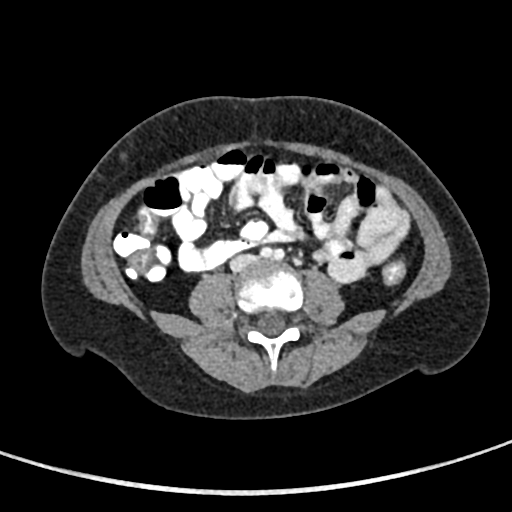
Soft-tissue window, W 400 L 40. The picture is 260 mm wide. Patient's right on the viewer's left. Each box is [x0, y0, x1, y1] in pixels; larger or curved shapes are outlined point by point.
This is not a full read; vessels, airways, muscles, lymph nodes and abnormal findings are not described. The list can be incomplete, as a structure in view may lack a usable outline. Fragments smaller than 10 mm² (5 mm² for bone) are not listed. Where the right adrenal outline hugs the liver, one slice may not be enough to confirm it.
Axial CT image, female, 5 years old, with contrast.
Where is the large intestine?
Outline 124,228 165,246 171,251 172,260 165,268 165,274 161,279 151,281 140,275 133,279 126,274 124,268 127,261 112,246 115,236; outline 167,175 175,175 178,178 178,190 182,199 182,205 177,211 171,215 163,216 154,213 145,206 143,202 143,190 146,186 153,186 156,179 159,178 162,180; outline 399,259 405,265 405,275 398,285 388,286 382,281 382,267 389,262.
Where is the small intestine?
Outline 141,204 149,212 159,218 154,238 144,235 138,231 136,214 138,207; outline 232,146 239,146 251,155 264,152 277,164 330,161 362,172 388,188 408,212 409,232 386,260 368,267 364,276 347,283 338,282 328,274 326,263 317,263 311,254 325,243 315,237 312,222 304,210 305,190 296,185 285,190 284,203 294,210 295,222 304,227 308,235 305,240 260,243 232,254 211,269 184,271 177,259 182,239 171,218 183,207 184,200 180,177 173,172 208,164 with a hole 231,179 234,182 228,194 230,209 240,212 257,206 269,216 276,228 269,232 262,218 253,217 242,225 238,240 219,239 198,248 193,242 207,228 205,208 212,198 219,196 223,183 with a hole 342,181 352,183 355,188 343,197 333,220 326,222 323,211 329,195 323,189 328,183.
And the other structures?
Bones: outline 280,272 293,276 298,282 302,296 299,307 296,309 285,309 278,306 270,307 267,305 261,305 247,311 238,304 237,296 249,282 258,282 263,278 269,278; outline 289,328 296,328 299,332 299,336 297,339 288,340 280,346 277,353 274,369 272,368 272,361 266,348 260,343 250,341 248,338 248,334 251,331 255,331 267,338 276,338
Skin surface: outline 206,96 313,96 341,102 380,121 424,161 466,218 487,271 487,316 479,337 462,359 443,371 408,375 358,399 323,411 274,419 227,420 187,416 160,409 140,397 108,363 73,353 55,339 42,305 42,272 56,228 76,192 109,148 134,126 165,108